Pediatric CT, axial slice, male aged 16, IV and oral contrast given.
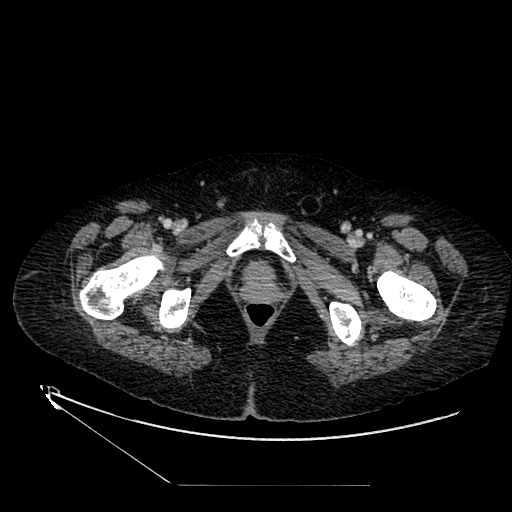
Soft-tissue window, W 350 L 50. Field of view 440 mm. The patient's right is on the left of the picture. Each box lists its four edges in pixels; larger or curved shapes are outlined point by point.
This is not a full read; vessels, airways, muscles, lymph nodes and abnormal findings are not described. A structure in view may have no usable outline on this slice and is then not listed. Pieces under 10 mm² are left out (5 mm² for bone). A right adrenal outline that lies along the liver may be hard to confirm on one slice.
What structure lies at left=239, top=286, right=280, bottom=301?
Prostate.
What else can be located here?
- Right proximal femur: outline (140, 256) (151, 256) (158, 263) (158, 269) (151, 280) (127, 294) (121, 300) (123, 309) (117, 316) (110, 319) (98, 318) (88, 314) (82, 305) (80, 292) (94, 272) (116, 268)
- Urinary bladder: left=242, top=260, right=276, bottom=284
- Rectum: left=244, top=302, right=276, bottom=331
- Left proximal femur: left=376, top=271, right=436, bottom=320
- Other bones: left=159, top=288, right=191, bottom=328; outline (254, 220) (256, 220) (261, 225) (261, 234) (258, 236) (258, 241) (260, 244) (257, 247) (247, 249) (235, 256) (228, 255) (226, 253) (226, 250) (230, 244) (243, 231) (246, 226) (249, 227) (249, 225); outline (270, 222) (280, 232) (291, 249) (295, 256) (294, 261) (289, 261) (274, 251) (266, 248) (264, 228); left=329, top=301, right=361, bottom=345
- Skin surface: outline (242, 152) (284, 152) (321, 158) (362, 178) (394, 184) (438, 200) (485, 229) (511, 257) (509, 295) (487, 362) (442, 387) (347, 419) (308, 424) (254, 418) (218, 421) (180, 413) (134, 397) (47, 353) (30, 340) (14, 312) (14, 283) (27, 253) (53, 223) (81, 203) (123, 184) (173, 172) (216, 156)